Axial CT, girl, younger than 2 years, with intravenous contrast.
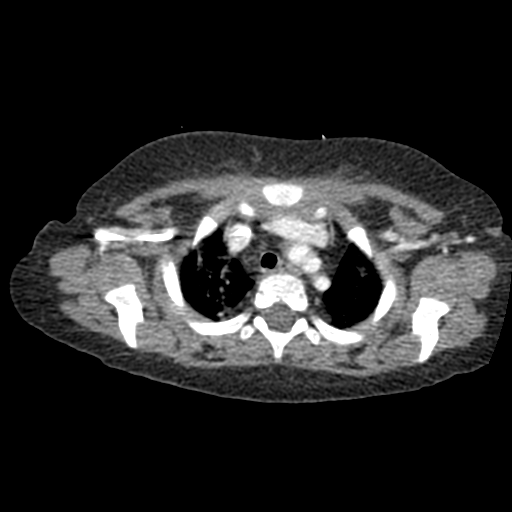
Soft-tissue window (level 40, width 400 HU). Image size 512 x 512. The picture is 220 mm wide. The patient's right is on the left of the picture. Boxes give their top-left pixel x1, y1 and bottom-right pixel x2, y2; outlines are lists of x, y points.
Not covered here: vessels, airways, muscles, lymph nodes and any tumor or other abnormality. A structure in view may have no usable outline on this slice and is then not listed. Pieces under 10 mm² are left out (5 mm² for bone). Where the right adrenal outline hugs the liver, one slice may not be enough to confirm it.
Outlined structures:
Right lung at outline [217, 230, 221, 232, 224, 258, 228, 261, 237, 260, 252, 280, 252, 285, 237, 304, 219, 312, 213, 319, 197, 311, 184, 297, 180, 266, 185, 256, 197, 250, 203, 240]. Esophagus at x1=266 y1=260 x2=299 y2=274. Spinal canal: outline [278, 303, 283, 303, 286, 305, 293, 314, 293, 322, 290, 327, 285, 331, 273, 329, 268, 324, 268, 311, 272, 306]. The left lung is at outline [350, 244, 356, 246, 373, 264, 381, 279, 382, 287, 375, 307, 365, 319, 350, 326, 338, 327, 330, 321, 325, 313, 322, 307, 322, 298, 331, 284, 340, 258]. Skeleton at outline [127, 284, 131, 284, 134, 286, 135, 294, 141, 304, 143, 319, 142, 321, 137, 322, 135, 325, 136, 345, 134, 347, 128, 344, 119, 328, 118, 311, 116, 307, 105, 298, 110, 291]; x1=163 y1=262 x2=183 y2=306; outline [240, 315, 243, 315, 246, 317, 246, 319, 239, 328, 230, 333, 224, 333, 219, 335, 202, 334, 196, 331, 190, 325, 190, 322, 222, 322, 230, 320]; x1=194 y1=216 x2=216 y2=243; x1=240 y1=203 x2=252 y2=215; x1=241 y1=326 x2=253 y2=338; outline [258, 316, 263, 319, 267, 328, 270, 331, 284, 334, 289, 332, 294, 324, 299, 319, 302, 318, 305, 320, 307, 327, 309, 329, 314, 330, 318, 334, 318, 342, 314, 343, 306, 335, 304, 331, 301, 331, 295, 334, 283, 346, 281, 354, 278, 357, 276, 357, 274, 354, 274, 348, 270, 341, 254, 325, 254, 319]; outline [278, 274, 287, 274, 293, 276, 301, 282, 307, 304, 304, 309, 292, 309, 281, 299, 263, 308, 258, 307, 255, 304, 260, 283, 267, 277]; outline [274, 185, 286, 185, 301, 188, 301, 196, 297, 201, 289, 205, 285, 203, 272, 203, 265, 196, 263, 189, 266, 186]; outline [317, 320, 320, 320, 338, 330, 354, 332, 360, 335, 361, 338, 355, 342, 343, 344, 329, 340, 320, 332, 315, 323, 315, 321]; x1=348 y1=227 x2=371 y2=254; x1=374 y1=280 x2=395 y2=321; outline [421, 298, 432, 298, 439, 302, 443, 302, 447, 305, 448, 310, 437, 319, 437, 341, 429, 355, 425, 359, 420, 361, 419, 356, 421, 352, 422, 342, 420, 339, 421, 337, 413, 332, 412, 320, 413, 314, 417, 309]. The outer skin contour is at outline [198, 130, 290, 138, 363, 136, 390, 140, 423, 152, 480, 188, 497, 207, 510, 229, 511, 239, 507, 299, 510, 303, 487, 359, 466, 373, 402, 393, 311, 403, 257, 402, 209, 395, 116, 369, 57, 341, 26, 321, 13, 303, 10, 279, 16, 264, 37, 235, 49, 224, 69, 214, 100, 177, 137, 148, 165, 136].